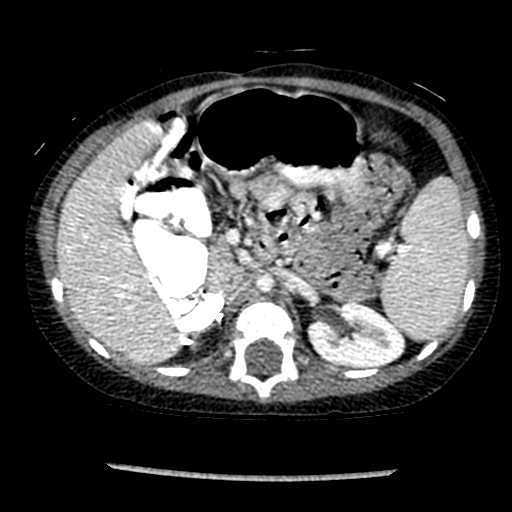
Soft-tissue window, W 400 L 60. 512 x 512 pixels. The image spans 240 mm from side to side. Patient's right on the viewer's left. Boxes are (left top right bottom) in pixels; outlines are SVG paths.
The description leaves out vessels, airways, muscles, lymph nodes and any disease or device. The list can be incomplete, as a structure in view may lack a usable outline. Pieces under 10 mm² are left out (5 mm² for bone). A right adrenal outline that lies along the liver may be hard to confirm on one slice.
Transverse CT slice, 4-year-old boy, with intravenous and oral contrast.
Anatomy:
Spinal canal: (248 341 279 374). Liver at outline M150 125L155 128L154 136L148 150L123 183L116 208L137 261L184 340L167 356L143 363L122 355L77 319L58 255L57 228L66 197L85 168L122 133Z. The spleen is at outline M439 175L453 179L457 188L464 228L466 273L459 306L451 323L440 336L425 340L408 335L392 322L383 303L382 288L392 263L402 249L404 222L412 204L426 185Z. Stomach: outline M258 85L275 87L287 93L300 90L322 93L342 102L358 116L365 169L354 187L338 193L329 188L296 185L276 165H267L251 175L233 176L216 171L207 164L196 144L198 116L219 96Z. The duodenum is at (207 235 242 291); (254 234 275 262). Small intestine at outline M168 109L180 110L194 117L192 142L205 164L204 189L212 231L205 246V289L225 301L207 328L191 333L178 328L140 261L119 211L124 187L156 136L157 126L149 118Z; outline M274 169L295 188L327 190L338 196L332 218L310 226L299 238L293 255L278 254L276 240L268 232L252 234L245 225L244 218V211L251 197L244 195L235 198L229 189L230 179L249 180L265 170Z. Large intestine at outline M375 150L394 156L413 182L365 246L366 257L376 273L377 292L362 300L339 301L295 271L300 242L308 231L332 221L338 203L361 187L369 154Z; (368 125 406 150). The left kidney is at outline M347 304L367 306L390 322L403 337L404 346L401 353L386 363L361 367L342 365L324 358L313 346L308 328L314 322L322 321L340 335L351 334L355 327L340 315L341 309Z. Skeleton at (52 278 62 301); (89 339 108 357); (157 367 188 376); outline M257 302H270L279 306L287 314L292 328L291 331H286L283 337L291 338L294 341L291 358L297 374L295 379L288 378L276 382L270 388L269 394L263 397L252 384L230 378L236 358L234 340L244 336L243 332L236 327L238 318L243 310Z with a hole M265 336L280 346L283 359L281 373L262 383L245 373L243 354L249 343Z; (345 369 376 377); (417 341 437 359); (463 280 474 310); (467 212 479 238). The outer skin contour is at outline M283 61L314 62L381 77L426 98L460 132L489 188L499 232V289L495 309L483 337L465 363L437 391L411 405L372 415L290 419L182 413L139 405L96 390L55 352L40 330L30 306L25 280L24 237L30 206L40 183L73 138L90 121L122 100L187 74L240 72Z.